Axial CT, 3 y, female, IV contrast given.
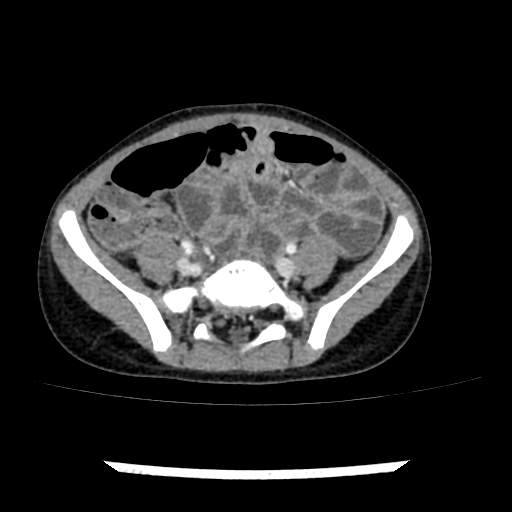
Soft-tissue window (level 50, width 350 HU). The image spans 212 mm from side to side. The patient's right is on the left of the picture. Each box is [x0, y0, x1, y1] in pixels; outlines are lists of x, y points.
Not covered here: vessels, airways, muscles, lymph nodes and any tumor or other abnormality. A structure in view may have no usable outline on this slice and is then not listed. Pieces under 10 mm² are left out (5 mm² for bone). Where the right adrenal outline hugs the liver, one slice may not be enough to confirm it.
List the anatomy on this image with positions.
| Structure | Location |
|---|---|
| Small intestine | outline 227,121 314,135 337,146 368,178 385,203 385,222 374,248 365,255 349,259 340,255 325,239 314,236 289,241 281,258 271,267 247,257 217,258 209,246 184,225 174,192 206,159 210,137 205,130 |
| Large intestine | outline 196,131 204,132 208,139 207,152 199,163 176,188 138,198 164,200 176,213 181,232 176,236 146,233 124,253 101,244 89,230 87,214 99,186 104,182 114,184 109,177 112,168 139,146 |
| Bones | outline 69,210 75,214 80,231 99,262 125,286 147,296 154,303 170,334 171,342 164,351 154,349 149,330 142,316 127,296 88,265 74,251 59,224 62,215; [163, 288, 196, 311]; [194, 324, 208, 338]; outline 237,260 248,260 261,266 284,295 301,308 302,314 294,318 282,304 277,302 265,306 258,304 234,306 226,305 217,299 213,301 204,294 202,291 204,282 221,268; [251, 324, 284, 345]; outline 399,216 403,216 407,220 412,230 413,235 411,241 394,262 361,285 339,307 328,326 323,345 316,349 313,348 308,340 320,308 350,290 375,265 390,240 |
| Skin surface | outline 243,103 286,106 316,118 376,156 411,190 425,218 431,250 429,286 413,331 393,355 368,370 337,378 274,385 203,384 133,377 98,369 76,358 50,330 37,287 40,242 57,197 82,170 154,120 190,107 |